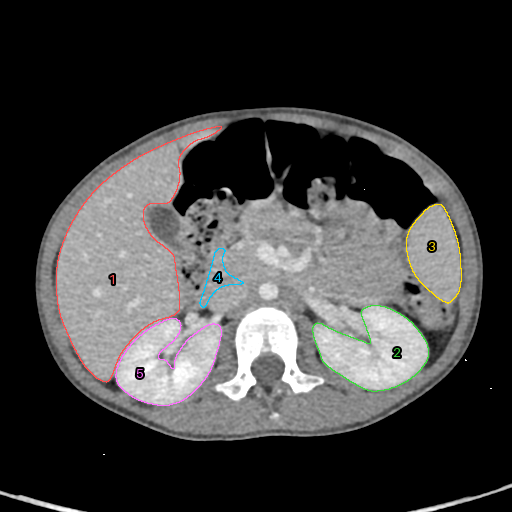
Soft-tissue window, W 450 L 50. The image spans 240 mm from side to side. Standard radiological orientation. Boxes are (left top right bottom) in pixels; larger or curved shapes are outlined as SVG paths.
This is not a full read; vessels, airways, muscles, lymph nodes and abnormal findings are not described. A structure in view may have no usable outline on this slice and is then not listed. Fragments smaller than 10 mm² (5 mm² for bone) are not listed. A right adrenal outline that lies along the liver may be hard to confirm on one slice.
Transverse CT slice, 6 y, female, contrast given.
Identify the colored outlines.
1: liver
2: left kidney
3: spleen
4: duodenum
5: right kidney
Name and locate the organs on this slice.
Spinal canal: (251 353 283 382)
Liver: outline M215 126L221 128L194 141L180 155L179 182L171 200L150 203L143 210V220L150 234L174 256L179 310L142 329L120 354L110 379L102 381L80 360L58 309L56 267L66 232L91 193L121 167L167 142Z; 42.7 cm²
Gallbladder: (145 205 185 253); 2.7 cm²
Spleen: outline M434 204H441L447 212L460 253V287L456 296L448 303L436 297L418 280L412 271L406 251V237L410 227L425 209Z; 8.8 cm²
Pancreas: (224 241 272 282); 2.9 cm²
Duodenum: outline M218 248H223L225 250L222 257L225 270L230 275L242 281L243 283L229 284L220 287L212 294L206 305L202 307L199 302L208 277L214 252Z; 2.1 cm²
Small intestine: outline M263 200H274L316 222L363 224L376 228L386 237L401 238L411 272L405 273L399 282L397 306L369 303L356 307L316 293L297 278L312 256L309 247L293 254L284 244L274 245L260 239L239 243L238 227L244 207Z; 22.2 cm²
Large intestine: outline M250 116L303 123L369 140L410 164L440 201L427 205L398 236L386 235L369 223L314 219L274 198L248 201L239 211L233 241L215 246L211 252L196 306L185 307L177 264V255L187 250L179 239L183 220L169 205L180 185V159L195 142Z; outline M408 274L413 276L433 297L452 309L454 320L448 329L441 332L426 329L415 322L400 307L398 303L399 288L402 280Z; 56.0 cm²
Right kidney: outline M169 318L179 320L180 330L158 357L166 360L172 368L176 354L185 341L204 326L218 324L221 336L211 369L201 384L179 402L157 405L129 395L118 385L115 374L130 344L147 329Z; 13.4 cm²
Left kidney: outline M370 305L385 306L406 317L421 333L428 347L427 360L414 376L395 387L377 391L364 389L328 367L321 359L312 332L317 322L369 343L360 312Z; 14.2 cm²
Bones: outline M270 307L285 313L293 324L297 338L295 362L299 370L303 374L318 376L323 381L308 391L296 393L282 379L285 369L282 358L270 350L261 351L250 364L255 383L248 388L243 397L232 399L216 389V386L228 382L237 373L238 356L235 339L238 326L248 313Z
Skin surface: outline M282 109L340 114L390 132L428 157L455 184L473 217L482 256L479 314L464 353L439 382L407 405L364 427L329 435L189 440L136 423L93 401L66 377L56 363L44 337L37 310L35 271L38 251L55 210L99 163L153 130L205 113L248 114Z